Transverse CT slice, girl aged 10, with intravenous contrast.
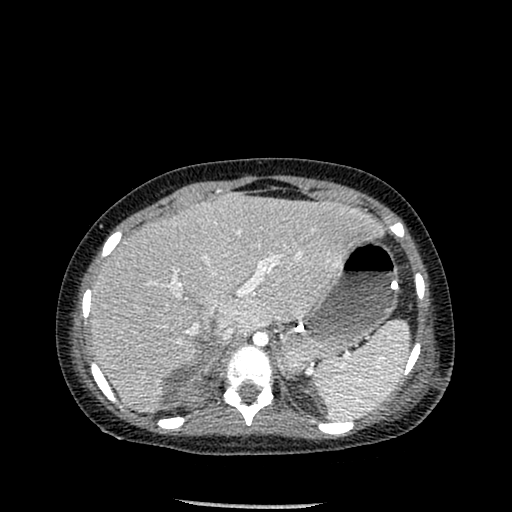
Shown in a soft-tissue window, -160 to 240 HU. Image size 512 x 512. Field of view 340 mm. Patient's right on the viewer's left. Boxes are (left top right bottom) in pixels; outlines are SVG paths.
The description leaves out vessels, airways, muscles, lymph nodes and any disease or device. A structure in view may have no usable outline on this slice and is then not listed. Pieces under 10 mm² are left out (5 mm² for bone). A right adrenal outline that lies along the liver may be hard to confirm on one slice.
Structures:
Liver at outline M225 195L343 204L372 217L383 227L384 233L359 241L345 252L327 287L304 314L260 327L245 335H232L217 352L191 361L169 374L162 382L159 403L153 411L133 409L114 389L96 349L91 308L100 271L115 250L140 229Z. Right kidney: (184 381 207 405). The vertebral canal is at (237 383 259 401). Left adrenal at outline M276 354H278L282 370L289 376L288 377H283L281 374L278 368Z. Stomach at outline M370 241L385 246L393 257L398 277L394 308L376 328L349 347L297 372L286 371L280 358L282 330L310 312L334 281L348 253L357 245Z. Spleen at outline M394 319L405 321L409 332L405 368L396 387L378 407L363 416L348 420L329 418L313 382L318 364L326 358L356 350L382 325Z. Bone at (82 290 91 317); outline M93 364H95L103 374L113 394V400L108 398L94 379L91 370Z; outline M116 232L120 233L119 241L107 255H103L102 252L105 243L108 238Z; (159 417 183 429); outline M244 346L257 349L266 357L270 370L267 383L272 395L271 401L254 414L249 425L246 423L240 411L235 406L228 403L224 397L226 391L232 386L230 376L237 378L242 374L236 369L235 365L231 370L230 364L239 357L237 355L234 356Z with a hole M244 378L252 379L258 385L263 387L257 398V402L250 406L241 404L239 402L240 398L235 391L236 386Z; (319 421 352 434); (391 223 403 236); (405 344 419 373); (415 274 424 297). Body surface (skin): outline M241 158H303L363 170L396 190L420 218L447 281L455 352L451 376L443 395L430 413L409 431L378 443L336 451L265 456L195 455L114 437L91 421L76 403L62 374L56 351V309L66 268L86 232L119 199L160 174L203 162Z.